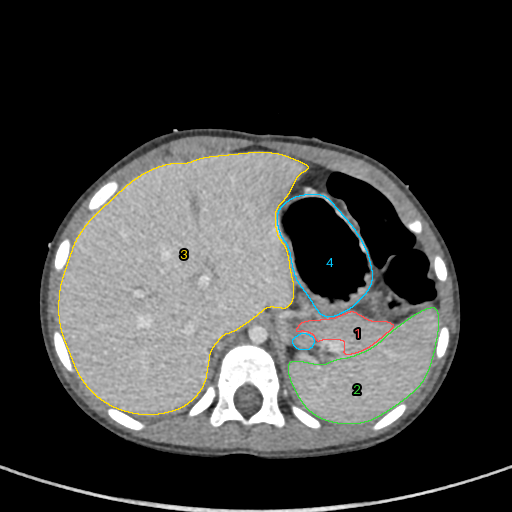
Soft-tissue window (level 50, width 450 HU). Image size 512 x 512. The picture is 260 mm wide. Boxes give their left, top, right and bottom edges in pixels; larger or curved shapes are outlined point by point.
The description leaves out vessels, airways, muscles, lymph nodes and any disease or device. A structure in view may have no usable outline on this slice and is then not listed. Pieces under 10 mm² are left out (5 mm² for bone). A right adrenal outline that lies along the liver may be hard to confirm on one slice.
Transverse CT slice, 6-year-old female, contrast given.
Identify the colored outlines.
1: pancreas
2: spleen
3: liver
4: stomach
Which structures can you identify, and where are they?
- Liver: outline (248, 152) (278, 153) (308, 166) (296, 178) (275, 212) (277, 234) (286, 248) (293, 281) (291, 303) (285, 308) (267, 307) (236, 330) (223, 335) (210, 352) (202, 388) (184, 406) (164, 413) (138, 414) (109, 405) (97, 397) (79, 376) (59, 323) (60, 284) (76, 238) (105, 204) (141, 174) (165, 164)
- Vertebral canal: outline (244, 385) (254, 386) (258, 389) (261, 394) (260, 407) (254, 413) (248, 415) (240, 412) (234, 404) (235, 392) (241, 386)
- Stomach: outline (304, 194) (320, 194) (334, 204) (360, 237) (371, 265) (372, 280) (366, 293) (352, 307) (334, 316) (320, 314) (296, 280) (288, 247) (277, 225) (280, 207) (289, 199); left=292, top=333, right=314, bottom=349
- Spleen: outline (430, 307) (438, 313) (433, 356) (423, 381) (406, 398) (381, 415) (360, 423) (328, 421) (305, 407) (290, 381) (289, 362) (325, 364) (353, 356) (375, 345) (414, 314)
- Pancreas: outline (350, 311) (356, 312) (372, 321) (390, 322) (393, 324) (393, 327) (369, 347) (351, 354) (345, 354) (343, 352) (344, 342) (342, 340) (323, 339) (317, 341) (307, 331) (296, 331) (296, 328) (301, 322) (334, 318)
- Large bowel: outline (332, 170) (367, 180) (387, 194) (402, 219) (418, 236) (419, 244) (430, 259) (431, 273) (439, 291) (436, 301) (414, 307) (401, 315) (384, 314) (383, 302) (388, 289) (374, 266) (364, 239) (346, 209) (324, 189) (324, 176)
- Bone: left=54, top=334, right=70, bottom=368; left=55, top=241, right=69, bottom=268; left=89, top=182, right=116, bottom=209; left=109, top=410, right=141, bottom=429; left=190, top=388, right=214, bottom=415; outline (239, 346) (256, 346) (270, 356) (278, 382) (276, 401) (283, 418) (281, 425) (249, 422) (259, 411) (264, 400) (260, 390) (249, 381) (241, 384) (233, 395) (233, 403) (241, 419) (229, 419) (218, 425) (211, 422) (212, 414) (219, 401) (218, 381) (222, 362) (231, 350); left=294, top=408, right=318, bottom=427; left=376, top=405, right=404, bottom=428; left=411, top=222, right=421, bottom=231; left=434, top=258, right=446, bottom=279; left=436, top=329, right=447, bottom=355
- Body surface (skin): outline (203, 128) (311, 137) (364, 154) (399, 178) (433, 222) (449, 252) (456, 275) (458, 340) (449, 369) (432, 399) (392, 438) (363, 449) (312, 457) (207, 457) (170, 453) (132, 443) (112, 433) (84, 412) (62, 385) (48, 356) (40, 321) (42, 272) (58, 227) (82, 193) (128, 153) (163, 134)